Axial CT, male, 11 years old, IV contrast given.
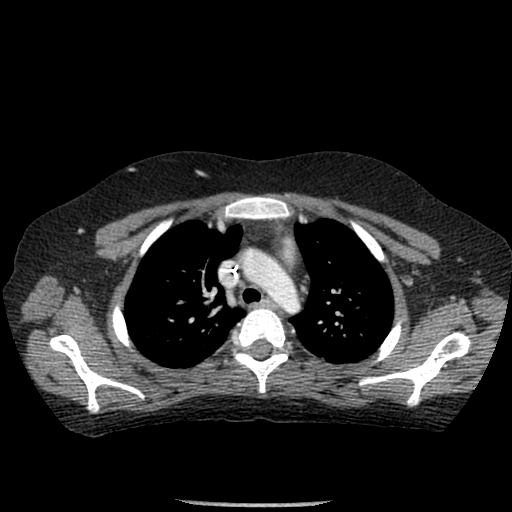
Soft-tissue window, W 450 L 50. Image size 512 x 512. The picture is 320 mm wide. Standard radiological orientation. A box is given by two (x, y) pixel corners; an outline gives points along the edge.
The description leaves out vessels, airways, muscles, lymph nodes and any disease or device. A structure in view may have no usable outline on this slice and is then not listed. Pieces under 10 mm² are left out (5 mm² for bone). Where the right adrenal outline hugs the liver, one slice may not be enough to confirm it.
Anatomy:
Vertebral canal at (251, 342)-(269, 358). Right lung at outline (187, 222) (200, 222) (222, 236) (229, 228) (240, 228) (237, 248) (215, 265) (216, 284) (206, 285) (206, 269) (211, 255) (195, 271) (199, 273) (199, 295) (208, 320) (227, 309) (238, 309) (243, 314) (232, 325) (214, 319) (210, 327) (199, 331) (209, 336) (215, 328) (227, 327) (225, 338) (206, 357) (185, 367) (169, 367) (152, 360) (138, 348) (126, 322) (126, 297) (148, 251) (167, 232) with a hole (179, 297) (188, 302) (175, 306) (173, 303) with a hole (167, 315) (176, 322) (170, 324) (165, 319); (217, 292)-(222, 300); area 42.2 cm². Left lung at outline (319, 220) (332, 220) (352, 232) (379, 265) (391, 289) (393, 311) (389, 329) (369, 354) (355, 361) (330, 361) (325, 355) (312, 352) (301, 341) (291, 320) (305, 309) (312, 286) (294, 228) with a hole (336, 281) (343, 282) (342, 292) (333, 296) (329, 289) (335, 286) with a hole (335, 309) (344, 314) (340, 319) (344, 324) (342, 330) (333, 324); area 38.5 cm². The esophagus is at (257, 300)-(275, 308). Bone at outline (61, 335) (68, 335) (75, 341) (79, 348) (80, 355) (86, 365) (93, 372) (109, 380) (135, 388) (142, 394) (143, 397) (118, 386) (110, 384) (99, 384) (94, 390) (98, 408) (95, 411) (90, 409) (88, 407) (87, 386) (78, 374) (71, 359) (65, 353) (53, 349) (50, 345) (52, 338); (113, 307)-(128, 345); outline (168, 221) (171, 222) (169, 226) (142, 253) (140, 250) (145, 239) (160, 224); (226, 198)-(288, 218); outline (237, 354) (246, 354) (258, 362) (262, 362) (274, 355) (279, 354) (286, 354) (287, 358) (285, 361) (278, 364) (267, 374) (265, 379) (265, 389) (264, 391) (260, 391) (260, 382) (258, 377) (250, 368) (240, 363) (236, 359) (235, 356); (238, 309)-(284, 347); outline (353, 224) (360, 227) (374, 239) (381, 249) (383, 258) (379, 259) (374, 255) (355, 231); outline (453, 333) (460, 333) (467, 337) (470, 342) (467, 351) (458, 357) (446, 360) (438, 372) (420, 388) (419, 396) (415, 403) (408, 403) (415, 385) (409, 378) (392, 377) (373, 383) (360, 384) (367, 378) (387, 376) (420, 366) (428, 358) (434, 348) (445, 337); outline (397, 325) (400, 329) (400, 334) (397, 342) (392, 350) (383, 359) (379, 359) (382, 344) (389, 333). The body surface (skin) is at outline (179, 150) (200, 150) (259, 160) (317, 151) (362, 154) (399, 169) (443, 202) (468, 214) (510, 242) (510, 298) (495, 345) (473, 390) (448, 423) (439, 429) (426, 430) (263, 420) (179, 421) (89, 437) (73, 431) (61, 421) (26, 368) (2, 298) (2, 289) (12, 270) (18, 244) (28, 226) (45, 212) (128, 164).